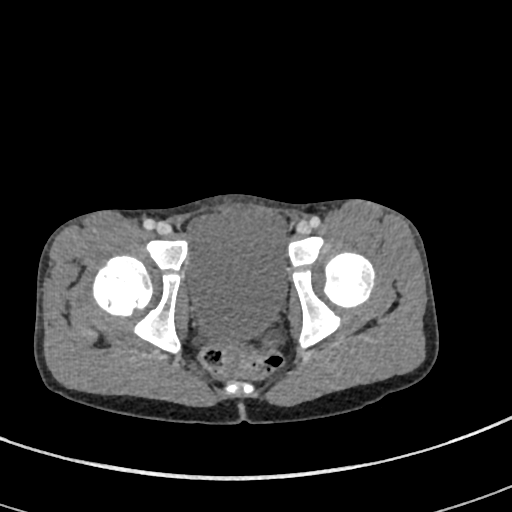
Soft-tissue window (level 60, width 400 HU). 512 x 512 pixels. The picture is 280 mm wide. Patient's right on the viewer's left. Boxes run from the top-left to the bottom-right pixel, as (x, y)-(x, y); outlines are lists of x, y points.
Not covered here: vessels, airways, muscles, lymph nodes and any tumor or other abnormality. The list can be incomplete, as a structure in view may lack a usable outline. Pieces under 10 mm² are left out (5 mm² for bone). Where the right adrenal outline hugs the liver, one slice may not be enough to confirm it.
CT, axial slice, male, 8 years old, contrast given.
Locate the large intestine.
Outline (271, 349) (277, 349) (281, 351) (284, 357) (284, 364) (277, 371) (262, 379) (260, 376) (261, 359) (262, 356); 1.7 cm².
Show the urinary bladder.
Outline (236, 210) (267, 210) (285, 219) (286, 290) (277, 314) (262, 332) (249, 339) (224, 342) (205, 337) (194, 320) (189, 288) (190, 226) (197, 216); 34.7 cm².
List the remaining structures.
- Rectum: outline (209, 343) (248, 344) (254, 346) (261, 354) (258, 367) (260, 381) (237, 379) (217, 381) (211, 378) (204, 372) (197, 360) (198, 351); 6.5 cm²
- Right femoral head: outline (116, 256) (129, 256) (138, 260) (145, 267) (152, 285) (152, 294) (147, 304) (131, 315) (109, 313) (98, 304) (93, 294) (93, 284) (99, 268) (106, 261); 8.5 cm²
- Left femoral head: outline (346, 252) (358, 254) (366, 258) (374, 271) (373, 286) (369, 297) (364, 302) (352, 307) (344, 307) (332, 302) (324, 291) (326, 282) (325, 266) (336, 255); 6.8 cm²
- Other bones: outline (172, 273) (175, 273) (179, 277) (179, 285) (173, 311) (173, 323) (179, 342) (179, 348) (174, 352) (163, 349) (140, 337) (135, 331) (136, 325) (159, 304) (164, 289) (163, 277); outline (155, 240) (182, 240) (186, 243) (187, 252) (185, 258) (178, 269) (163, 269) (152, 258) (147, 249) (147, 246) (150, 242); (228, 385)-(236, 391); (244, 385)-(251, 392); outline (311, 237) (317, 237) (322, 240) (322, 244) (317, 256) (310, 263) (303, 265) (295, 265) (292, 262) (288, 251) (290, 244); outline (302, 271) (309, 272) (312, 291) (339, 319) (339, 324) (331, 333) (306, 347) (302, 346) (300, 343) (303, 314) (293, 279) (293, 275) (296, 272)
- Skin surface: outline (222, 194) (248, 194) (286, 203) (355, 198) (386, 206) (404, 216) (415, 227) (423, 243) (437, 316) (439, 343) (427, 374) (414, 385) (356, 411) (275, 425) (188, 425) (150, 421) (87, 407) (49, 389) (34, 358) (34, 318) (38, 265) (54, 231) (73, 218) (98, 210) (163, 209)